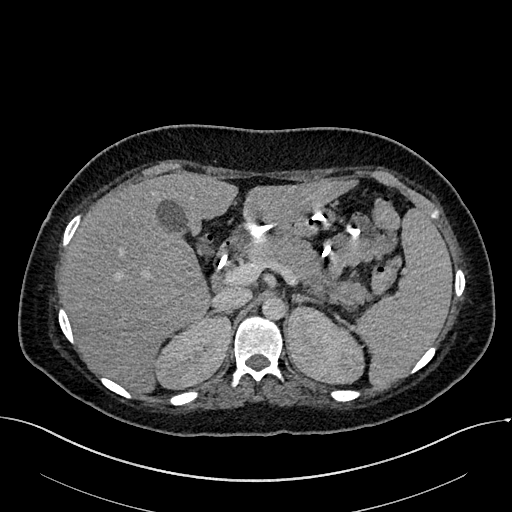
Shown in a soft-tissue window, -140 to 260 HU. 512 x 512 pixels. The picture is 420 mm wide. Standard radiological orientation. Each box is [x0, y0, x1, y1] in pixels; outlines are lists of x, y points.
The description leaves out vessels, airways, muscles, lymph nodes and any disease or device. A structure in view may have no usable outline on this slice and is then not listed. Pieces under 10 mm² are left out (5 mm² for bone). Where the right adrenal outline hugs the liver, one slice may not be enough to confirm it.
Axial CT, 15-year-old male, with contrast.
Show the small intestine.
Outline 355,211 364,214 377,229 394,232 397,241 393,251 382,260 373,259 369,263 362,261 354,268 346,265 340,277 325,283 324,289 327,297 327,301 325,301 305,290 302,285 322,275 324,270 322,245 328,238 344,228.
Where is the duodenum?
Outline 238,226 244,227 251,234 251,239 245,251 247,260 230,268 224,274 227,283 227,289 215,294 211,286 211,276 213,272 213,262 215,256 222,243.
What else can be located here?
Liver: outline 174,174 225,182 233,185 237,193 224,213 201,220 200,232 196,236 191,233 188,211 178,199 163,195 155,201 153,216 157,225 164,232 181,237 195,254 207,283 209,302 198,319 170,333 160,343 152,368 153,390 134,393 92,371 77,349 60,297 60,273 66,250 78,226 97,204 138,182; outline 330,180 355,180 357,183 340,195 297,217 265,222 252,222 244,217 243,209 246,196 254,187 284,186
Gallbladder: [155, 198, 189, 234]
Right kidney: outline 215,315 224,315 230,321 227,350 218,369 204,381 190,387 169,389 162,386 155,372 162,349 184,329
Large intestine: [195, 231, 217, 258]; [371, 255, 402, 296]; [372, 194, 401, 229]
Right adrenal gland: [205, 309, 229, 317]
Stomach: outline 321,207 333,211 336,217 330,228 321,231 313,239 279,237 273,239 259,238 252,240 252,233 243,224 244,222 258,224 292,220
Spinal canal: [245, 354, 270, 371]
Pancreas: outline 278,239 297,240 311,246 321,258 323,266 320,274 313,279 303,281 299,280 295,272 280,261 251,261 247,256 248,248 253,242 257,240; [327, 280, 366, 305]
Left kidney: outline 300,307 320,311 354,337 364,360 363,372 357,379 344,384 327,383 309,377 295,366 288,348 287,325 290,313
Left adrenal gland: outline 302,296 313,297 323,302 323,305 311,301 304,301 298,304 295,301 295,299
Spleen: outline 415,207 428,217 447,249 451,298 439,333 408,373 391,385 376,386 369,379 371,352 358,333 356,322 379,300 394,294 400,278 408,272 402,245 402,220 405,213
Skeleton: outline 60,310 64,311 68,319 73,339 72,341 70,341 65,335 60,326; outline 77,216 79,217 79,222 69,241 66,244 64,244 64,233 66,228 68,224; outline 102,378 110,380 122,387 130,396 126,397 106,387 102,382; [171, 392, 196, 405]; [233, 317, 281, 385]; [332, 390, 358, 401]; outline 430,348 434,349 432,357 427,363 413,372 412,370 415,365; [455, 270, 464, 295]
Outer skin contour: outline 174,124 210,124 252,130 314,126 352,128 390,138 424,158 447,179 467,207 489,260 495,296 495,322 491,338 479,360 454,385 410,413 369,427 316,435 166,435 113,419 65,391 26,358 18,337 20,292 36,237 60,193 89,160 133,134